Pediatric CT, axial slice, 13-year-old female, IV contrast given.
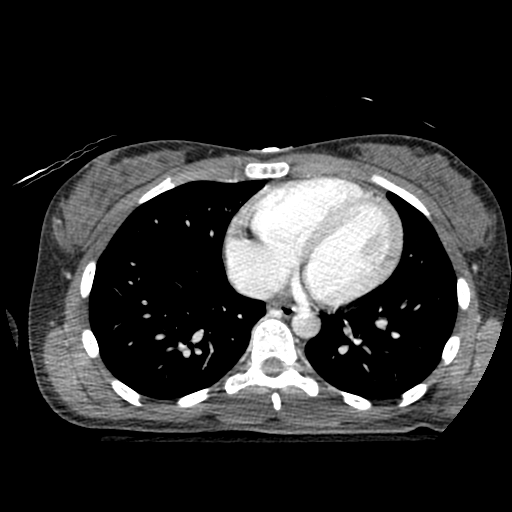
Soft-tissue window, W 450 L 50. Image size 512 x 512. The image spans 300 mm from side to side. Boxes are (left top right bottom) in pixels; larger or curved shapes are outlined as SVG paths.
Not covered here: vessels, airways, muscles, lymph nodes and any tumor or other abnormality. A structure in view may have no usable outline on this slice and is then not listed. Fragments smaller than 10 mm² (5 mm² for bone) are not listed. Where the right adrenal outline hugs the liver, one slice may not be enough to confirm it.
Anatomy:
[{"structure": "spinal canal", "location": ["outline M271 357L279 358L283 365V370L281 373L274 377L267 375L261 369L262 362Z"]},
{"structure": "right lung", "location": ["outline M253 181L260 182L261 186L238 202L223 234L220 256L225 278L233 290L240 296L262 302L265 308L251 326L243 352L218 379L200 389L175 397H155L137 391L108 368L92 329L90 294L100 257L137 208L169 190L190 182L237 184Z with a hole M199 327L206 331L198 345L203 352L200 356L184 359L176 350H164L179 339L185 342Z with a hole M164 329L167 336L158 342L154 340L153 336Z with a hole M208 339L214 346V352L202 370L201 365L209 351Z"]},
{"structure": "left lung", "location": ["outline M390 193L418 211L433 229L455 277L457 305L451 331L435 366L419 382L400 393L389 397H368L341 389L325 379L310 362L306 345L320 333L322 316L340 314L341 331L347 341L339 344L337 353L343 356L353 345L370 356L372 354L362 334H355L352 330L347 315L372 301L376 291L389 279L402 259L404 225L388 197Z with a hole M406 298L408 305L400 310L398 306Z with a hole M380 303L388 313L389 328L385 332L373 325L374 313Z with a hole M392 328L401 334L398 340L389 336L388 331Z"]},
{"structure": "heart", "location": ["outline M324 176L369 188L393 207L402 233L401 251L394 269L375 287L334 306L317 305L309 297L300 281L299 265L272 297L257 299L240 293L228 279L224 253L228 228L235 215L268 184Z"]},
{"structure": "esophagus", "location": ["(279 304 295 320)"]},
{"structure": "right breast", "location": ["outline M162 149L181 150L187 160L116 199L82 250L75 255L64 253L53 233L52 217L81 174L96 160L112 151L127 157Z"]},
{"structure": "left breast", "location": ["outline M355 141L426 148L453 161L473 182L493 212L496 223L493 245L480 252L463 250L447 215L427 192L401 175L358 161L342 151L344 144Z"]},
{"structure": "skeleton", "location": ["outline M91 262H93L95 268L91 287L88 293L85 296H82L80 292L82 275L86 266Z", "outline M85 330H89L92 333L97 343L98 350L97 354L94 357L88 355L83 346L82 334Z", "outline M114 380L121 382L133 390L139 396L137 400L140 404L135 405L119 395L112 386V382Z", "outline M167 178H169L174 185L172 187L158 193L145 201H139L144 194Z", "outline M205 389L207 390L206 397L196 404L182 407L178 403L181 398L194 392Z", "outline M265 318L279 320L289 330L296 354L292 367L301 376L310 378L317 384L316 395H309L294 385L282 388L250 384L233 393L226 391L227 380L236 374H244L250 367L253 332Z with a hole M270 356L279 358L286 367L277 377L265 375L260 368L262 361Z", "outline M278 162H284L288 166L287 172L279 177H250L246 173V167L249 164H270Z", "(271 393 280 409)", "outline M342 392L363 398L369 402V407L366 409H358L350 405L345 401L344 396L341 393Z", "outline M373 176H379L413 195L421 202L427 210L428 214H425L398 194L374 181L372 179Z", "outline M419 384H425V391L422 395L406 405H400L403 401L404 393Z", "outline M453 336H457L459 338V347L453 359L449 363H446L442 357V354L446 343Z", "outline M461 278L468 285L470 292L469 303L466 308H463L458 301L457 284L458 280Z"]},
{"structure": "outer skin contour", "location": ["outline M364 134H404L444 146L484 180L497 200L505 223L511 272L501 328L475 388L445 427L90 428L75 425L52 410L38 388L30 360L28 306L44 215L56 191L76 171L104 152L149 140H191L245 151H273Z"]}]